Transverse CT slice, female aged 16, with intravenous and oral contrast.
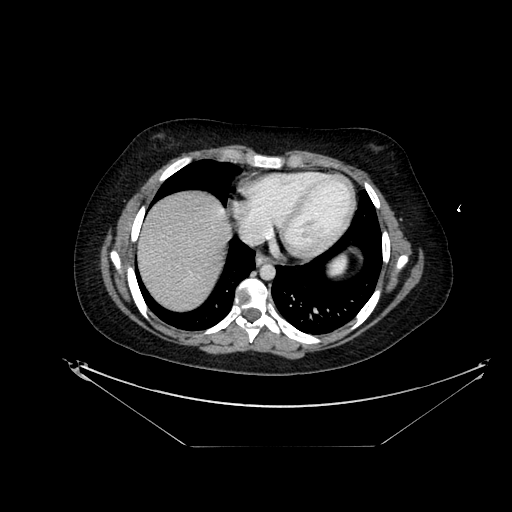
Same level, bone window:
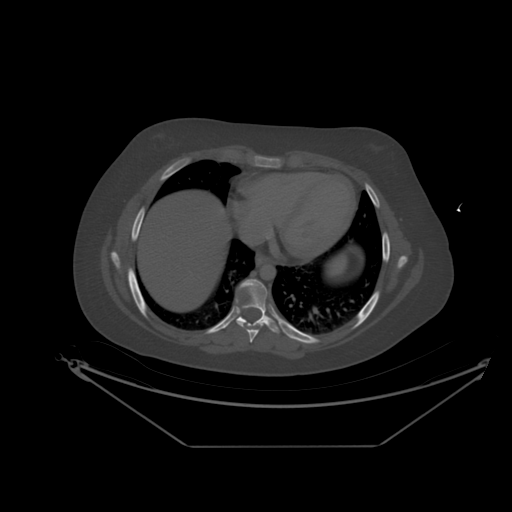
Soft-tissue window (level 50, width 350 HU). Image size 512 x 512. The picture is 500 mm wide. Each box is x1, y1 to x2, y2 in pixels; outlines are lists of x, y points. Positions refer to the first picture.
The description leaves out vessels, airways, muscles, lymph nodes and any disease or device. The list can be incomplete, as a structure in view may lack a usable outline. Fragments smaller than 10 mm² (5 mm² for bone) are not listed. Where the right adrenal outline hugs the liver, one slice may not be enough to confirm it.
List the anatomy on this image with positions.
| Structure | Location |
|---|---|
| Right breast | outline [182, 119, 210, 120, 230, 124, 234, 131, 233, 140, 225, 145, 178, 155, 163, 163, 148, 167, 135, 167, 118, 161, 124, 150, 142, 131, 157, 124] |
| Liver | outline [189, 190, 208, 192, 218, 200, 225, 210, 232, 236, 226, 244, 220, 272, 207, 297, 193, 309, 178, 311, 161, 304, 146, 287, 138, 266, 137, 246, 150, 209, 166, 196] |
| Right lung | outline [234, 238, 240, 240, 255, 253, 253, 257, 255, 265, 236, 284, 229, 310, 216, 323, 203, 329, 183, 329, 162, 320, 148, 306, 142, 292, 144, 289, 157, 304, 170, 312, 184, 314, 199, 308, 217, 287, 224, 271, 230, 242]; outline [199, 160, 228, 162, 240, 170, 230, 179, 227, 199, 224, 202, 209, 190, 196, 188, 180, 189, 156, 198, 156, 194, 166, 180, 185, 166] |
| Heart | outline [252, 170, 333, 170, 341, 173, 351, 182, 355, 195, 355, 210, 349, 224, 328, 248, 306, 259, 293, 257, 278, 238, 256, 246, 246, 244, 229, 219, 227, 200, 234, 195, 232, 183, 236, 177] |
| Vertebral canal | x1=245 y1=307 x2=261 y2=321 |
| Esophagus | outline [257, 255, 263, 256, 270, 262, 262, 263, 257, 266] |
| Left lung | outline [363, 191, 373, 205, 381, 234, 381, 266, 375, 286, 359, 310, 341, 324, 318, 333, 303, 331, 276, 306, 272, 284, 277, 267, 298, 268, 311, 264, 328, 252, 348, 231] with a hole [350, 239, 364, 251, 364, 268, 355, 279, 332, 286, 323, 279, 323, 263] with a hole [291, 293, 296, 298, 295, 301, 288, 297] with a hole [313, 305, 323, 317, 309, 322, 307, 313] |
| Left breast | outline [340, 128, 368, 128, 394, 140, 409, 160, 412, 170, 411, 181, 403, 187, 385, 188, 355, 165, 302, 147, 301, 137, 307, 129] |
| Stomach | x1=327 y1=253 x2=348 y2=276 |
| Bone | outline [113, 251, 117, 254, 119, 258, 120, 266, 118, 268, 116, 267, 111, 257, 111, 253]; outline [130, 268, 134, 273, 137, 286, 145, 304, 145, 315, 138, 308, 130, 290, 127, 278, 128, 270]; outline [142, 208, 144, 209, 142, 223, 137, 237, 133, 240, 131, 237, 131, 228, 135, 217]; outline [184, 158, 188, 158, 189, 160, 164, 179, 160, 179, 160, 177, 168, 167]; outline [250, 278, 259, 281, 267, 291, 265, 297, 265, 314, 275, 322, 279, 330, 275, 332, 265, 324, 261, 326, 257, 325, 256, 328, 258, 332, 250, 341, 248, 333, 236, 322, 234, 318, 224, 328, 216, 332, 208, 333, 207, 331, 223, 320, 234, 306, 237, 306, 240, 310, 238, 315, 251, 324, 262, 315, 262, 312, 256, 307, 242, 307, 248, 304, 251, 301, 252, 297, 248, 289, 246, 287, 241, 288, 240, 285, 242, 282]; x1=254 y1=156 x2=279 y2=167; outline [269, 305, 271, 305, 274, 311, 281, 319, 297, 330, 314, 337, 317, 341, 312, 343, 304, 343, 290, 338, 282, 330, 278, 321, 272, 315]; outline [375, 292, 378, 292, 379, 296, 373, 309, 360, 324, 354, 327, 353, 326, 358, 320, 358, 313]; outline [366, 184, 368, 184, 375, 192, 379, 200, 378, 207, 373, 203, 366, 190]; x1=382 y1=232 x2=390 y2=261; x1=397 y1=255 x2=407 y2=267 |
| Body surface (skin) | outline [180, 118, 264, 126, 370, 128, 392, 138, 407, 155, 447, 239, 453, 280, 442, 307, 394, 345, 369, 359, 339, 369, 302, 375, 270, 377, 189, 367, 136, 353, 108, 339, 88, 320, 76, 293, 74, 247, 80, 220, 96, 185, 128, 144, 146, 128] |